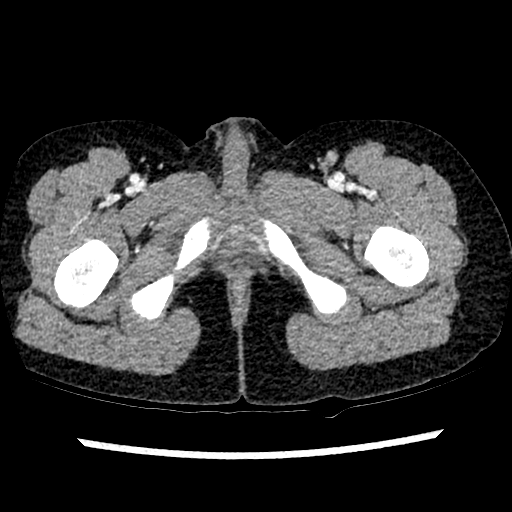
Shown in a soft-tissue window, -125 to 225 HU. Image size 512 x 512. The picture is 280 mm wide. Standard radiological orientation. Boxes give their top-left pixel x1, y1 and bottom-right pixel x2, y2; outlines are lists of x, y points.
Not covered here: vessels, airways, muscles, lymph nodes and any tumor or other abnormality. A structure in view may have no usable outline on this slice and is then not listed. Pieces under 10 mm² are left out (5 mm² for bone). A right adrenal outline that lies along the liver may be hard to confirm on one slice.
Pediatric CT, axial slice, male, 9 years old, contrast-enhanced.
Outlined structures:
| Label | Position |
|---|---|
| Right proximal femur | outline [95, 239, 101, 241, 113, 252, 118, 260, 117, 265, 101, 292, 91, 302, 80, 307, 65, 303, 59, 297, 54, 285, 58, 266, 66, 256] |
| Left proximal femur | outline [380, 227, 397, 229, 416, 238, 423, 245, 427, 254, 428, 269, 420, 281, 412, 285, 394, 283, 382, 275, 364, 256, 363, 252, 374, 232] |
| Other bones | outline [169, 275, 173, 277, 172, 290, 159, 315, 149, 319, 137, 313, 131, 304, 132, 296, 146, 286]; outline [203, 219, 206, 220, 206, 228, 209, 236, 205, 249, 183, 267, 176, 269, 185, 235, 193, 225]; outline [265, 221, 275, 224, 285, 233, 307, 269, 316, 275, 327, 278, 344, 289, 346, 300, 336, 311, 331, 313, 320, 311, 310, 297, 298, 273, 270, 250, 268, 245, 269, 241, 266, 239] |
| Skin surface | outline [232, 117, 256, 120, 282, 138, 293, 138, 330, 122, 399, 120, 425, 127, 454, 146, 476, 173, 510, 229, 510, 298, 497, 335, 489, 346, 458, 371, 412, 389, 371, 399, 328, 399, 289, 407, 248, 404, 199, 407, 150, 403, 85, 391, 34, 372, 20, 353, 1, 299, 1, 212, 25, 151, 50, 132, 88, 122, 148, 122, 181, 138, 193, 140, 214, 124] |